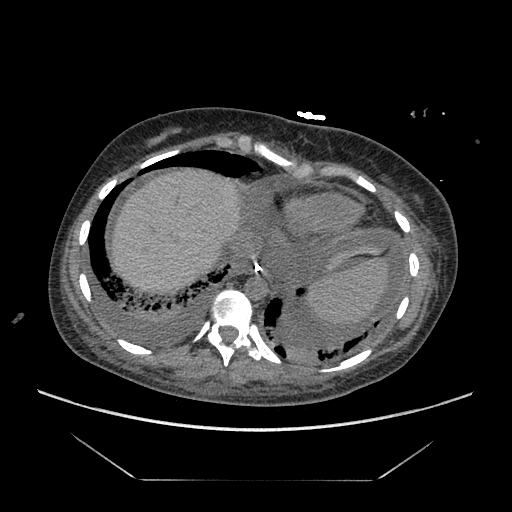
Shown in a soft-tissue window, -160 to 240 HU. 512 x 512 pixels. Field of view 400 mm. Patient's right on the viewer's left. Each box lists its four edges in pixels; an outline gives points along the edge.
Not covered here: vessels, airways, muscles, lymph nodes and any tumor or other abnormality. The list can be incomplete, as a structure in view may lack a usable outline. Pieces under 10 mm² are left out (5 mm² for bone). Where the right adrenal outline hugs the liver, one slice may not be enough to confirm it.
CT, axial slice, female aged 15.
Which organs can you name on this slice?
Right lung, right breast, liver, spinal canal, esophagus, heart, spleen and left breast.
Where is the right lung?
Outline (122, 184) (122, 189) (109, 209) (103, 231) (103, 245) (109, 270) (105, 275) (99, 277) (94, 272) (90, 262) (90, 247) (88, 244) (88, 236) (90, 233) (92, 221) (100, 204) (113, 189); outline (202, 150) (219, 150) (230, 154) (237, 154) (254, 161) (258, 168) (238, 177) (224, 175) (204, 167) (172, 165) (157, 169) (150, 168) (152, 165) (166, 158) (186, 152).
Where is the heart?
Outline (315, 191) (336, 191) (346, 194) (363, 205) (363, 214) (347, 229) (314, 236) (295, 237) (286, 227) (282, 205) (291, 196).
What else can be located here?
- Right breast: outline (200, 108) (210, 108) (217, 114) (218, 128) (214, 132) (186, 139) (129, 162) (120, 161) (112, 153) (112, 142) (130, 128) (163, 114)
- Liver: outline (177, 170) (199, 170) (229, 180) (238, 194) (238, 220) (222, 250) (203, 274) (174, 291) (153, 292) (130, 284) (119, 274) (112, 253) (112, 237) (128, 199) (152, 180); outline (364, 244) (379, 245) (381, 246) (382, 251) (375, 254) (357, 253) (350, 256) (331, 270) (324, 270) (325, 263) (339, 251) (349, 247)
- Spinal canal: left=220, top=325, right=237, bottom=342
- Esophagus: left=247, top=258, right=266, bottom=276
- Spleen: outline (379, 256) (387, 260) (389, 280) (380, 302) (363, 321) (351, 325) (337, 325) (317, 316) (308, 307) (304, 298) (308, 286) (336, 272)
- Left breast: outline (387, 157) (397, 157) (401, 159) (426, 178) (437, 190) (445, 203) (437, 216) (430, 218) (421, 216) (382, 180) (379, 168) (382, 161)
- Bones: left=79, top=275, right=89, bottom=298; left=80, top=221, right=89, bottom=243; left=99, top=180, right=115, bottom=198; outline (120, 340) (140, 346) (149, 352) (132, 353) (120, 344); outline (167, 152) (175, 153) (143, 166) (143, 164) (150, 158); left=197, top=323, right=209, bottom=338; outline (227, 290) (237, 291) (245, 296) (251, 308) (248, 323) (257, 329) (261, 339) (277, 357) (278, 362) (271, 361) (263, 356) (257, 359) (253, 357) (250, 352) (257, 346) (249, 334) (247, 335) (249, 344) (237, 346) (234, 341) (238, 336) (238, 329) (233, 325) (220, 325) (217, 329) (221, 339) (220, 343) (223, 346) (231, 348) (233, 351) (227, 363) (224, 363) (220, 351) (210, 341) (208, 335) (211, 327) (216, 322) (214, 315) (216, 299) (221, 293); outline (261, 146) (263, 146) (289, 163) (287, 165) (282, 165) (269, 159) (258, 151) (257, 149); outline (367, 350) (369, 351) (369, 354) (360, 362) (342, 369) (329, 370) (332, 368) (336, 368) (345, 360); left=357, top=177, right=374, bottom=191; outline (397, 212) (407, 220) (409, 224) (409, 229) (407, 231) (405, 231) (398, 223) (395, 216); left=397, top=298, right=407, bottom=317; left=409, top=254, right=418, bottom=275
- Skin surface: outline (190, 108) (235, 108) (284, 118) (310, 116) (382, 144) (414, 166) (439, 190) (455, 227) (455, 280) (433, 328) (406, 363) (384, 378) (341, 397) (305, 405) (253, 407) (196, 401) (149, 389) (85, 360) (66, 344) (52, 317) (48, 278) (54, 243) (74, 193) (100, 153) (123, 131) (148, 118)